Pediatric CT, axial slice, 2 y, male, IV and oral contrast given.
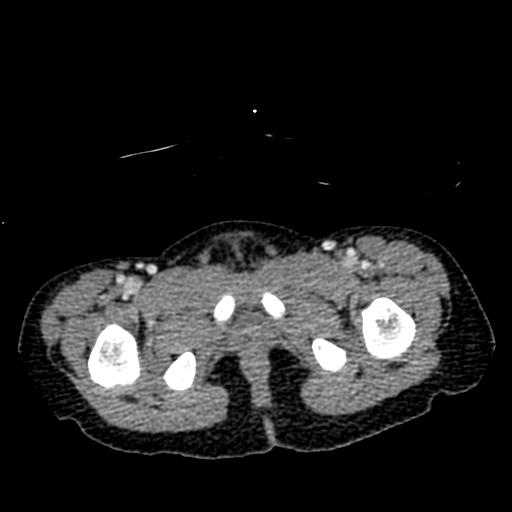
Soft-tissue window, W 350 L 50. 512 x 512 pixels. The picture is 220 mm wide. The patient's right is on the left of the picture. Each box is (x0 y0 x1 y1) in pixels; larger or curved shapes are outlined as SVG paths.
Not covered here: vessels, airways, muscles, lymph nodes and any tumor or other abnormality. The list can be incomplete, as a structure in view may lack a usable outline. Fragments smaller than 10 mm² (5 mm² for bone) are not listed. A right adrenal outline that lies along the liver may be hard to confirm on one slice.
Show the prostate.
At (235 316 272 351); 2.2 cm².
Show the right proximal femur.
At (88 324 139 387); 4.5 cm².
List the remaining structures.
Left proximal femur: (362 297 414 357); 4.5 cm²
Other bones: (164 352 195 390); (214 295 234 320); (262 293 284 316); (312 338 346 371)
Skin surface: outline M230 220L268 222L308 234H324L353 226H398L434 239L462 268L488 318L492 347L481 374L467 389L439 400L405 423L343 447L317 452L275 450L225 459L130 453L98 443L56 413L30 375L19 344L24 314L36 292L51 278L75 266L105 258L152 254L199 228Z